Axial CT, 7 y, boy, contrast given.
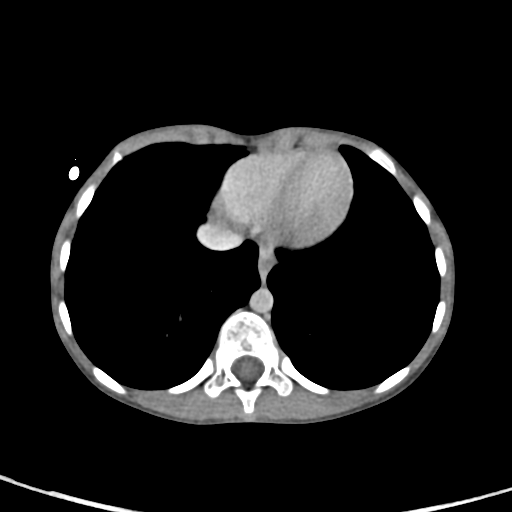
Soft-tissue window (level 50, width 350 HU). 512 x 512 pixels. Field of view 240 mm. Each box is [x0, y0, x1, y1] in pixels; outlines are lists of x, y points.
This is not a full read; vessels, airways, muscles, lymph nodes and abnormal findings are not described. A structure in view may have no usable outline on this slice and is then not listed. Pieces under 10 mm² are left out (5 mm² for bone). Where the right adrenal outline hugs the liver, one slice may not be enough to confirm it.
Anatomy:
| Label | Position |
|---|---|
| Vertebral canal | [233, 356, 262, 380] |
| Right lung | outline 161,144 184,144 196,148 226,146 243,151 242,155 210,174 207,203 193,230 193,237 211,252 228,252 246,242 254,244 259,285 221,322 210,351 188,379 170,387 144,389 116,380 80,346 66,304 66,269 80,219 110,171 141,150; area 71.1 cm² |
| Left lung | outline 342,146 358,150 393,177 425,225 439,277 431,328 417,352 384,379 354,389 321,385 294,366 272,324 274,294 268,286 268,275 283,265 280,253 311,250 327,242 346,223 354,201 354,176 340,150; area 56.4 cm² |
| Heart | outline 298,149 334,152 349,170 351,197 341,221 329,234 302,247 275,245 241,231 216,212 214,201 218,190 234,163 252,154; area 23.6 cm² |
| Esophagus | [258, 252, 274, 274] |
| Bone | [59, 303, 70, 333]; [60, 242, 69, 269]; [77, 186, 93, 215]; [94, 368, 123, 393]; [114, 152, 120, 161]; outline 208,359 212,363 213,370 211,373 186,391 179,393 172,393 170,391 170,389 192,378 201,369; outline 240,312 252,313 266,324 277,351 277,368 291,383 291,389 286,395 281,395 271,385 258,386 256,384 265,367 257,356 248,353 235,358 230,366 230,371 239,382 238,386 229,385 214,397 205,391 206,384 217,370 216,353 220,346 222,328 232,316; [236, 389, 259, 412]; outline 285,357 288,358 292,366 302,376 326,389 327,391 325,393 314,392 304,387 295,379 285,373 282,370 282,361; [370, 150, 394, 172]; [376, 368, 408, 392]; [414, 197, 429, 223]; [433, 302, 445, 331]; [436, 248, 445, 275] |
| Body surface (skin) | outline 181,124 209,125 239,134 292,126 331,129 376,146 409,177 433,209 447,235 453,273 451,307 445,330 424,366 406,386 369,407 325,421 193,424 159,417 134,407 103,390 87,375 66,344 55,318 52,257 56,237 83,184 120,143 140,132 |